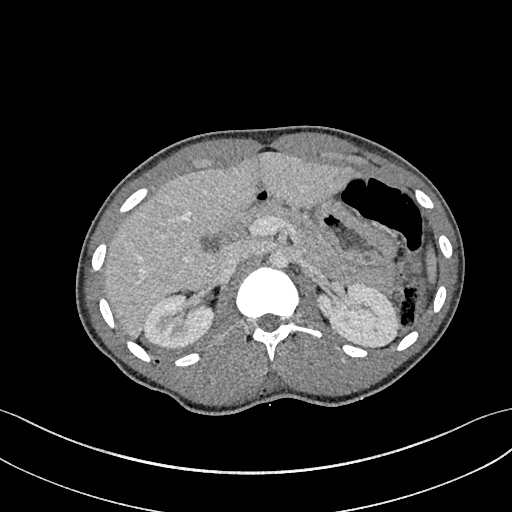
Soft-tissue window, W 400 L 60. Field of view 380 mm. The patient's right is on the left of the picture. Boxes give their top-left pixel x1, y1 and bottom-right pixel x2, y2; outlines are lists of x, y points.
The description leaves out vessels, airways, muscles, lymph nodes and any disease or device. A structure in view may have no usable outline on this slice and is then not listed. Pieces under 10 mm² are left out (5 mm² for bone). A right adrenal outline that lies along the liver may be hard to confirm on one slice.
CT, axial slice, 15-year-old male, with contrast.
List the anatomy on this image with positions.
| Organ or tissue | Where |
|---|---|
| Spinal canal | outline [267, 313, 271, 313, 278, 318, 277, 328, 271, 331, 263, 329, 259, 324, 260, 317] |
| Liver | outline [269, 152, 360, 172, 347, 179, 335, 192, 312, 204, 276, 197, 258, 173, 257, 192, 246, 207, 227, 225, 206, 230, 199, 236, 199, 247, 219, 258, 216, 274, 198, 287, 160, 297, 148, 310, 139, 334, 134, 338, 130, 336, 110, 305, 105, 281, 106, 256, 120, 226, 159, 188, 180, 175, 222, 168] |
| Gallbladder | outline [207, 231, 214, 233, 223, 244, 221, 249, 217, 253, 207, 251, 203, 249, 199, 244, 200, 236] |
| Spleen | outline [430, 245, 435, 257, 435, 278, 433, 283, 430, 281, 428, 277, 426, 263, 426, 255] |
| Stomach | outline [326, 200, 340, 204, 359, 220, 390, 237, 397, 247, 395, 255, 387, 261, 376, 264, 352, 261, 343, 256, 324, 237, 310, 215, 280, 205, 281, 202, 286, 202, 301, 206, 314, 206] |
| Pancreas | outline [269, 205, 306, 214, 313, 221, 324, 241, 343, 260, 353, 266, 378, 267, 394, 262, 392, 295, 390, 296, 366, 283, 351, 282, 344, 285, 340, 281, 328, 277, 303, 256, 296, 229, 291, 223, 276, 215, 265, 214, 255, 217, 258, 210] |
| Duodenum | outline [261, 187, 265, 188, 269, 192, 270, 198, 267, 203, 256, 210, 252, 220, 247, 226, 247, 233, 244, 236, 237, 239, 231, 239, 224, 235, 221, 231, 227, 228, 248, 207] |
| Large intestine | outline [363, 175, 379, 178, 406, 191, 423, 215, 421, 262, 427, 285, 427, 301, 417, 325, 402, 335, 396, 311, 400, 246, 390, 233, 359, 217, 338, 196, 348, 181] |
| Right kidney | outline [172, 294, 184, 295, 188, 309, 200, 304, 209, 305, 213, 311, 213, 319, 209, 327, 194, 342, 185, 347, 170, 349, 159, 347, 150, 342, 145, 337, 144, 325, 152, 307, 161, 299] |
| Left kidney | outline [352, 284, 361, 284, 380, 291, 393, 306, 397, 319, 397, 331, 395, 337, 387, 344, 368, 347, 349, 341, 331, 327, 329, 320, 320, 310, 317, 297, 321, 292, 334, 300, 343, 302, 348, 296, 348, 287] |
| Bones | outline [102, 244, 106, 248, 104, 260, 99, 269, 95, 270, 92, 265, 92, 257, 96, 249]; outline [102, 299, 107, 302, 112, 313, 114, 322, 113, 327, 111, 327, 106, 322, 101, 314, 99, 303]; outline [140, 189, 146, 190, 146, 193, 141, 200, 132, 208, 123, 212, 120, 211, 120, 208, 124, 202, 133, 193]; outline [129, 341, 137, 344, 142, 348, 149, 356, 149, 361, 145, 361, 134, 355, 127, 345]; outline [192, 353, 198, 355, 199, 359, 197, 361, 186, 366, 176, 365, 176, 360]; outline [262, 267, 281, 271, 292, 282, 297, 292, 298, 302, 291, 315, 282, 318, 280, 315, 268, 312, 256, 318, 249, 318, 238, 308, 236, 298, 241, 284, 252, 272]; outline [290, 323, 292, 323, 295, 326, 317, 330, 321, 335, 318, 337, 308, 332, 300, 330, 291, 330, 283, 339, 276, 344, 274, 349, 274, 355, 271, 359, 265, 344, 261, 341, 254, 339, 253, 337, 256, 328, 260, 328, 265, 332, 273, 332, 281, 325, 287, 325]; outline [345, 345, 350, 345, 362, 349, 366, 352, 366, 354, 361, 357, 351, 356, 344, 351, 343, 347]; outline [414, 331, 417, 333, 415, 341, 406, 348, 399, 350, 397, 347, 400, 342, 408, 334]; outline [416, 190, 423, 192, 431, 200, 433, 206, 427, 208, 421, 205, 416, 198]; outline [441, 286, 445, 288, 445, 299, 439, 310, 434, 311, 434, 299]; outline [442, 235, 447, 238, 451, 245, 451, 254, 449, 257, 446, 257, 443, 254, 439, 246, 439, 238] |
| Skin surface | outline [283, 126, 324, 126, 350, 132, 391, 150, 422, 173, 445, 201, 461, 237, 464, 272, 459, 301, 444, 332, 426, 354, 398, 379, 367, 397, 343, 405, 318, 405, 285, 397, 235, 413, 197, 413, 170, 396, 130, 378, 91, 340, 80, 319, 76, 302, 76, 274, 82, 246, 92, 221, 113, 189, 160, 150, 208, 132, 278, 129] |